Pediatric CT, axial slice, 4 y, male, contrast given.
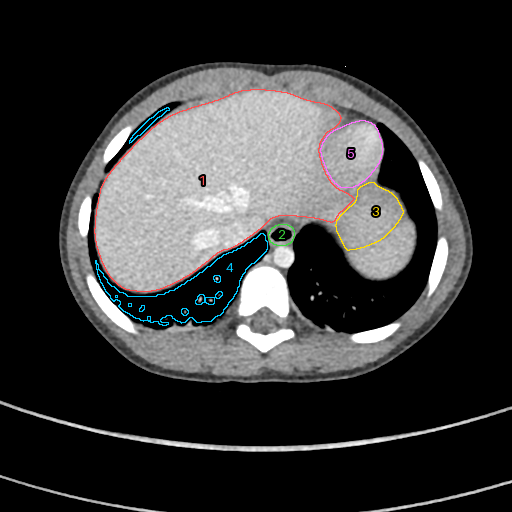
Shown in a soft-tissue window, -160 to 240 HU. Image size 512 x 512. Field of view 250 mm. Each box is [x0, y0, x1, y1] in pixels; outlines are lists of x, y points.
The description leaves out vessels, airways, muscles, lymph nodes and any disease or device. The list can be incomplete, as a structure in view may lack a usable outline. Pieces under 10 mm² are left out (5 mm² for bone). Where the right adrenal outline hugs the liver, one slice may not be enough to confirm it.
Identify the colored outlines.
1: liver
2: esophagus
3: stomach
4: right lung
5: heart
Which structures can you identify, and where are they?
[{"structure": "liver", "location": ["outline 250,89 287,92 327,104 339,113 339,123 325,134 318,151 330,181 351,195 353,200 332,222 295,215 273,217 242,242 218,252 189,275 163,288 136,291 121,287 107,273 95,241 96,208 105,178 132,146 163,119"]},
{"structure": "right lung", "location": ["outline 260,233 265,235 266,251 245,270 233,298 223,312 211,321 196,322 190,317 181,323 167,315 160,320 168,324 162,325 157,321 135,318 118,306 118,300 110,298 97,274 95,260 107,281 120,292 128,296 163,294", "outline 166,107 168,107 169,110 167,110 161,116 158,117 140,135 138,135 129,143 129,140 132,135 149,118"]},
{"structure": "spinal canal", "location": ["outline 262,308 269,309 274,314 276,319 275,326 270,332 266,334 257,331 252,324 254,315"]},
{"structure": "esophagus", "location": ["outline 278,224 287,224 293,228 294,236 290,243 286,245 276,245 270,242 268,238 268,233 272,227"]},
{"structure": "left lung", "location": ["outline 381,126 407,149 419,169 435,217 433,256 419,294 402,313 368,329 336,329 325,321 317,323 307,315 290,290 288,273 296,261 294,241 305,228 310,226 320,231 331,242 341,261 360,280 371,284 410,276 412,272 408,267 418,249 420,232 416,216 410,212 404,194 381,179 386,154 with a hole 316,280 324,294 311,302 309,295 317,290"]},
{"structure": "heart", "location": ["outline 359,120 371,122 377,128 382,143 381,158 375,169 364,181 353,187 340,187 328,174 320,148 330,132"]},
{"structure": "stomach", "location": ["outline 368,182 374,182 391,192 397,198 403,213 395,226 380,240 364,247 347,250 336,231 336,220 355,201 357,189"]},
{"structure": "spleen", "location": ["outline 404,217 412,221 416,230 415,243 408,261 400,270 387,277 373,278 362,273 346,254 379,243"]},
{"structure": "skeleton", "location": ["[78, 197, 90, 235]", "outline 90,275 98,284 108,299 130,321 134,331 131,332 120,327 99,306 92,295 87,282 87,278", "[104, 127, 130, 161]", "outline 243,324 246,325 253,333 267,335 282,329 289,329 293,332 293,336 281,341 267,351 261,351 237,334 239,326", "outline 266,266 277,270 285,281 288,299 287,314 284,317 281,317 265,305 249,315 241,315 239,308 244,281 251,272", "outline 391,324 398,324 398,326 388,336 376,342 361,343 356,342 352,339 352,336 355,334 369,330 374,330", "outline 420,162 426,165 438,185 441,195 440,208 436,207 432,200 420,168", "outline 442,238 445,240 447,244 446,263 437,285 429,294 430,271 438,242"]},
{"structure": "outer skin contour", "location": ["outline 211,62 305,63 350,74 389,97 415,122 451,176 465,208 471,233 472,256 467,277 440,320 417,342 380,367 349,379 318,383 202,383 172,379 146,371 128,360 100,334 78,305 62,267 59,235 64,201 80,164 107,123 138,91 176,70"]}]